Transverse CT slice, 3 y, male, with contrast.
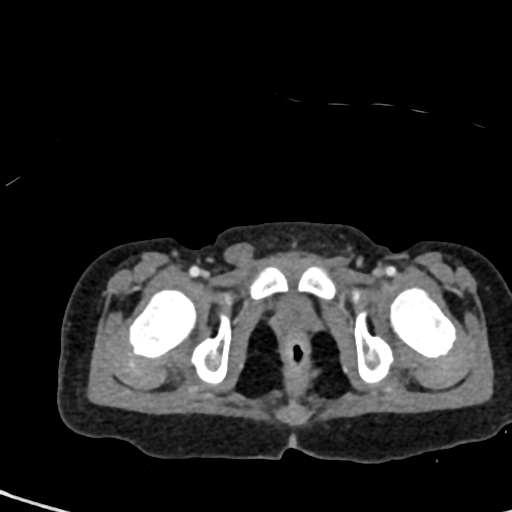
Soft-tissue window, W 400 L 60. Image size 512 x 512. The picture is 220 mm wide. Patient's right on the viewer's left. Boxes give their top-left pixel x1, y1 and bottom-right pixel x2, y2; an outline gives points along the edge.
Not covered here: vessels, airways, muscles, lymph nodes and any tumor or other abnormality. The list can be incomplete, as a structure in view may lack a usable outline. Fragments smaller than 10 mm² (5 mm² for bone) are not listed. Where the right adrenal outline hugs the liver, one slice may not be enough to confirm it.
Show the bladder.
Outline [286, 294, 304, 295, 311, 302, 315, 312, 315, 318, 308, 328, 299, 331, 291, 330, 286, 328, 282, 324, 278, 314, 278, 304, 280, 299].
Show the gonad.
At x1=224 y1=243 x2=252 y2=263.
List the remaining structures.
- Rectum: outline [298, 332, 302, 332, 306, 335, 309, 350, 309, 370, 305, 384, 301, 387, 295, 385, 293, 382, 284, 353, 284, 343, 286, 337, 291, 333]
- Upper right femur: outline [162, 290, 176, 290, 187, 296, 195, 309, 195, 323, 189, 333, 165, 353, 157, 357, 135, 354, 134, 347, 129, 340, 130, 327, 143, 312, 150, 299]
- Upper left femur: outline [410, 288, 420, 288, 425, 291, 453, 326, 453, 343, 442, 355, 428, 357, 420, 353, 408, 345, 392, 326, 390, 320, 392, 303, 401, 293]
- Remaining bones: outline [223, 318, 226, 318, 229, 323, 230, 334, 227, 367, 223, 378, 216, 383, 211, 383, 204, 380, 198, 374, 192, 361, 192, 356, 196, 348, 201, 343, 207, 339, 215, 337, 218, 334]; outline [268, 268, 274, 268, 278, 270, 284, 277, 287, 286, 282, 291, 276, 291, 263, 297, 255, 298, 251, 294, 251, 288, 260, 275]; outline [310, 268, 319, 269, 330, 280, 334, 287, 334, 293, 331, 297, 325, 298, 310, 291, 304, 291, 300, 289, 300, 280, 303, 274]; outline [362, 314, 364, 316, 365, 327, 368, 333, 372, 336, 380, 338, 389, 347, 392, 357, 387, 372, 382, 378, 374, 382, 369, 382, 363, 379, 358, 369, 355, 327, 357, 318]
- Body surface (skin): outline [280, 221, 341, 224, 390, 247, 401, 248, 427, 241, 450, 242, 470, 248, 486, 258, 510, 281, 510, 427, 467, 445, 398, 461, 359, 464, 298, 453, 272, 459, 161, 459, 119, 441, 82, 435, 66, 424, 57, 402, 62, 321, 76, 283, 94, 260, 129, 242, 165, 238, 200, 245, 235, 227]